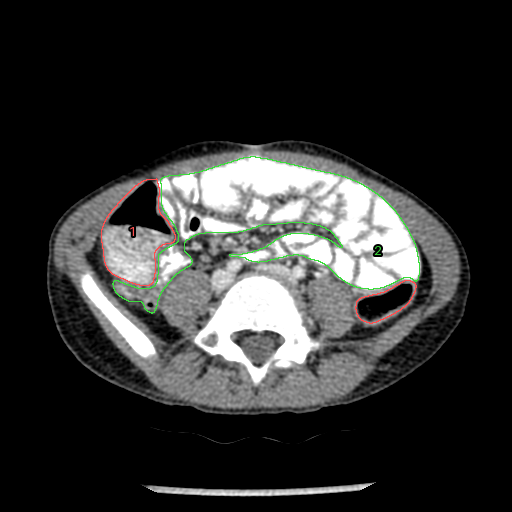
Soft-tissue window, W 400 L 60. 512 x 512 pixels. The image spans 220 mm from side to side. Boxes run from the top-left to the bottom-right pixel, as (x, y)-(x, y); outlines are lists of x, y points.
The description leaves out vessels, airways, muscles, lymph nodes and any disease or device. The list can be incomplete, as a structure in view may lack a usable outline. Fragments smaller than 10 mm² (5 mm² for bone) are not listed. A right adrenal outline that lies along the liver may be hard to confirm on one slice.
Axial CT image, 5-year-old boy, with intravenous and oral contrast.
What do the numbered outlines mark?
1: large bowel
2: small bowel
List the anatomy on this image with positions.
- Small bowel: outline (250, 156) (345, 176) (377, 193) (396, 211) (415, 243) (418, 279) (404, 277) (384, 287) (360, 288) (342, 280) (323, 263) (302, 255) (259, 262) (229, 255) (257, 250) (290, 233) (314, 234) (342, 246) (324, 227) (288, 222) (263, 224) (238, 232) (199, 233) (187, 239) (184, 250) (192, 262) (163, 289) (152, 313) (140, 301) (128, 301) (119, 296) (113, 288) (114, 280) (138, 288) (153, 286) (157, 280) (158, 254) (178, 240) (176, 229) (161, 205) (160, 179) (198, 172)
- Large bowel: outline (156, 178) (159, 187) (158, 208) (171, 226) (175, 239) (155, 251) (153, 282) (139, 285) (120, 278) (107, 269) (101, 229) (111, 210) (135, 185) (143, 180); outline (404, 280) (410, 280) (416, 285) (411, 299) (404, 307) (395, 313) (372, 323) (363, 321) (358, 317) (355, 306) (356, 301) (359, 298) (383, 292)
- Bone: outline (86, 274) (89, 274) (101, 292) (113, 306) (145, 335) (153, 346) (155, 351) (153, 354) (144, 357) (136, 352) (102, 311) (89, 298) (82, 287) (82, 277); outline (246, 278) (267, 278) (283, 287) (300, 314) (306, 334) (318, 344) (301, 363) (292, 361) (286, 367) (268, 366) (256, 383) (244, 364) (228, 360) (218, 353) (212, 354) (194, 340) (225, 295) with a hole (245, 328) (270, 329) (285, 339) (261, 368) (254, 367) (229, 337) (232, 332)
- Body surface (skin): outline (286, 140) (319, 144) (357, 160) (412, 192) (451, 227) (465, 252) (469, 290) (463, 314) (442, 346) (414, 371) (375, 394) (343, 405) (288, 414) (224, 415) (159, 403) (114, 385) (83, 365) (63, 341) (48, 298) (48, 248) (52, 232) (63, 214) (100, 186) (187, 144)